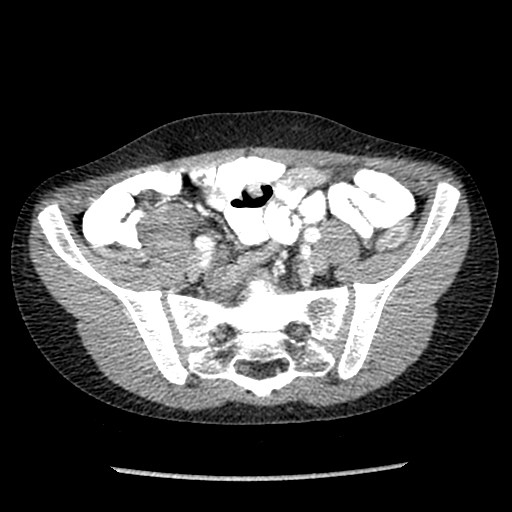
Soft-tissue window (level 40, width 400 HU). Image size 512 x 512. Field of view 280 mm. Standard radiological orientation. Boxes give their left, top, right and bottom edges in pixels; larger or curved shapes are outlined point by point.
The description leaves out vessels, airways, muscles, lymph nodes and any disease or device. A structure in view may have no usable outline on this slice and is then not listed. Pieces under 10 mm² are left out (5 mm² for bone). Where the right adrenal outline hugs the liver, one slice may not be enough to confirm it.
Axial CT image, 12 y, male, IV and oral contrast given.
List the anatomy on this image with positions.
The small intestine is at outline (246, 155) (291, 166) (308, 166) (319, 172) (326, 170) (345, 181) (351, 180) (361, 169) (382, 172) (409, 190) (414, 203) (409, 212) (370, 237) (365, 237) (337, 215) (328, 212) (317, 223) (304, 226) (292, 243) (282, 245) (248, 271) (230, 290) (223, 292) (211, 291) (206, 283) (206, 268) (215, 246) (214, 238) (207, 232) (167, 230) (145, 248) (94, 243) (83, 232) (87, 208) (122, 180) (160, 169) (211, 166). The large intestine is at left=92, top=246, right=146, bottom=262; outline (404, 218) (411, 219) (413, 223) (410, 234) (397, 246) (385, 251) (378, 252) (375, 247) (376, 240) (378, 237) (388, 228). Bones at outline (54, 204) (57, 205) (74, 243) (99, 274) (119, 287) (136, 292) (155, 289) (161, 292) (159, 299) (169, 324) (173, 346) (184, 362) (183, 366) (187, 372) (182, 384) (171, 382) (160, 371) (130, 314) (126, 313) (127, 308) (123, 302) (111, 290) (71, 267) (55, 252) (38, 219) (45, 208); outline (440, 183) (449, 184) (459, 192) (453, 213) (438, 240) (389, 293) (390, 298) (383, 305) (366, 357) (351, 377) (341, 377) (336, 367) (323, 375) (298, 375) (280, 388) (272, 389) (269, 394) (259, 396) (227, 378) (200, 377) (189, 368) (188, 355) (199, 347) (181, 344) (182, 335) (167, 302) (170, 290) (176, 295) (231, 308) (235, 290) (247, 282) (262, 279) (275, 282) (279, 290) (290, 297) (347, 288) (348, 303) (334, 339) (310, 336) (306, 324) (297, 320) (289, 321) (278, 330) (292, 342) (303, 344) (311, 340) (325, 346) (339, 361) (355, 309) (353, 284) (383, 281) (405, 263) (421, 237) with a hole (225, 321) (242, 333) (217, 343) (208, 342) (206, 332) with a hole (277, 357) (288, 360) (288, 370) (263, 380) (237, 374) (232, 365) (239, 358) (265, 362). Skin surface: outline (258, 110) (316, 114) (367, 134) (437, 152) (460, 164) (479, 190) (497, 245) (497, 281) (483, 325) (463, 354) (430, 385) (398, 403) (348, 418) (288, 425) (188, 424) (124, 411) (83, 392) (42, 355) (16, 303) (11, 277) (11, 246) (16, 221) (25, 201) (48, 178) (99, 158) (168, 122) (206, 113).